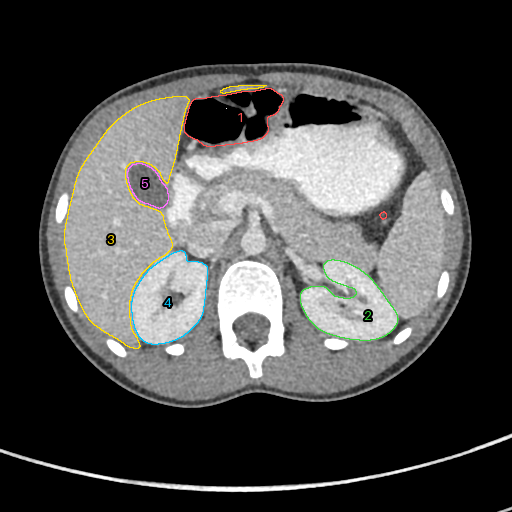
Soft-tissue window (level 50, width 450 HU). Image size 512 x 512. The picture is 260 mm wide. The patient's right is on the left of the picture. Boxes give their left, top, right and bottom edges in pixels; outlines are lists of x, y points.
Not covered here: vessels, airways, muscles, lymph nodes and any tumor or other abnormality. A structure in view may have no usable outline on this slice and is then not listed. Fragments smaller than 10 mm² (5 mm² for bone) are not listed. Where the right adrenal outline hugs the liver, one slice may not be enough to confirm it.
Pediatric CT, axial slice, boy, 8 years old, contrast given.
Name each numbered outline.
1: large bowel
2: left kidney
3: liver
4: right kidney
5: gallbladder
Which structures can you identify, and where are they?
Vertebral canal: left=239, top=314, right=266, bottom=340
Liver: outline (172, 96) (186, 96) (189, 101) (168, 182) (153, 166) (142, 161) (131, 162) (125, 169) (132, 196) (140, 204) (161, 212) (172, 242) (171, 249) (141, 274) (132, 289) (130, 324) (140, 345) (133, 348) (101, 330) (84, 313) (70, 280) (64, 229) (78, 172) (106, 130) (132, 108); left=220, top=85, right=266, bottom=93
Gallbladder: left=127, top=163, right=168, bottom=208
Spleen: outline (423, 171) (430, 175) (439, 197) (443, 224) (442, 260) (427, 306) (416, 315) (403, 318) (384, 291) (377, 269) (377, 256) (401, 214) (408, 188)
Stomach: outline (297, 92) (319, 93) (351, 102) (388, 129) (405, 159) (403, 182) (393, 197) (366, 214) (341, 217) (316, 210) (291, 183) (275, 175) (238, 169) (217, 175) (205, 183) (185, 169) (181, 158) (186, 154) (264, 139) (270, 133) (269, 119)
Pancreas: outline (236, 172) (253, 172) (286, 182) (327, 224) (376, 243) (373, 267) (367, 271) (338, 257) (315, 260) (293, 249) (278, 229) (272, 205) (265, 198) (252, 193) (227, 192) (217, 202) (227, 216) (198, 222) (200, 201) (208, 184)
Duodenum: left=165, top=166, right=202, bottom=247
Small bowel: left=334, top=220, right=361, bottom=235
Large bowel: outline (265, 88) (271, 88) (281, 94) (283, 101) (278, 111) (267, 118) (268, 131) (262, 138) (242, 143) (206, 146) (184, 132) (186, 115) (193, 99); left=379, top=211, right=386, bottom=219
Right kidney: outline (179, 250) (185, 252) (188, 261) (202, 262) (207, 266) (202, 315) (183, 336) (165, 343) (147, 343) (138, 336) (132, 320) (131, 301) (134, 290) (149, 268)
Left kidney: outline (331, 259) (359, 268) (377, 285) (397, 314) (397, 323) (389, 333) (370, 340) (349, 339) (326, 333) (308, 319) (300, 303) (303, 289) (324, 286) (335, 296) (344, 298) (352, 297) (356, 293) (353, 288) (332, 281) (326, 276) (323, 264)
Bone: left=56, top=194, right=68, bottom=222; left=65, top=287, right=77, bottom=311; left=107, top=339, right=126, bottom=356; left=166, top=344, right=183, bottom=355; outline (242, 261) (269, 267) (275, 274) (281, 291) (284, 351) (279, 356) (268, 355) (262, 360) (262, 374) (259, 377) (250, 375) (242, 358) (226, 357) (222, 348) (218, 315) (220, 282) (231, 265) with a hole (248, 311) (263, 314) (271, 325) (268, 341) (255, 352) (238, 345) (231, 328) (232, 322); left=324, top=338, right=347, bottom=349; left=393, top=327, right=411, bottom=344; left=437, top=272, right=448, bottom=297; left=441, top=190, right=453, bottom=214
Body surface (skin): outline (277, 62) (320, 64) (372, 76) (404, 92) (425, 113) (451, 155) (467, 203) (471, 252) (463, 291) (446, 324) (428, 348) (400, 373) (363, 393) (331, 401) (304, 401) (255, 393) (201, 407) (172, 406) (146, 399) (111, 380) (81, 353) (65, 332) (49, 301) (40, 266) (39, 229) (54, 168) (64, 146) (85, 116) (107, 97) (131, 84) (191, 66)